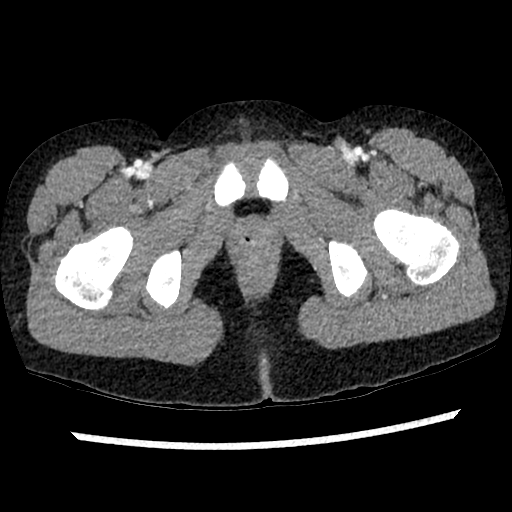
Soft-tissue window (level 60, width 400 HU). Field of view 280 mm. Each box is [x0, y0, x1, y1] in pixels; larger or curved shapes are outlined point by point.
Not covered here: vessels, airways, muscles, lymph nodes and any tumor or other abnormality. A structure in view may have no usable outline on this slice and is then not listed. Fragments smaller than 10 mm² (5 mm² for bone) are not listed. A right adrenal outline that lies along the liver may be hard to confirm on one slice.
Axial CT, 9 y, girl, contrast-enhanced.
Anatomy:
[{"structure": "right proximal femur", "location": ["outline 114,226 121,226 132,235 133,243 129,254 108,287 112,294 107,305 97,310 81,307 56,289 55,276 58,267 75,244 86,242"]},
{"structure": "left proximal femur", "location": ["outline 385,209 427,218 441,224 454,235 458,242 457,254 450,268 441,277 427,285 416,283 406,272 409,264 383,246 373,221 377,214"]},
{"structure": "other bones", "location": ["outline 173,251 179,252 181,257 182,267 180,275 180,288 175,301 169,306 165,307 158,303 149,294 146,289 146,284 150,270 156,260 161,256 169,254", "outline 230,163 232,163 235,166 242,177 241,178 245,184 244,193 239,198 235,199 230,203 226,205 220,205 215,200 214,197 214,186 225,166", "outline 268,159 273,161 277,165 283,172 287,180 288,191 283,200 273,200 268,197 260,195 258,192 256,184 259,179 259,174 265,162", "outline 331,241 344,243 351,246 357,252 367,272 362,284 349,296 344,295 338,290 333,279 328,249 329,243"]},
{"structure": "outer skin contour", "location": ["outline 250,99 283,102 322,119 336,118 370,105 402,106 439,116 467,133 493,166 510,219 510,293 495,337 466,355 380,387 309,402 261,403 230,410 132,403 33,372 18,349 1,299 1,213 22,162 47,139 79,125 123,118 167,131 208,106"]}]